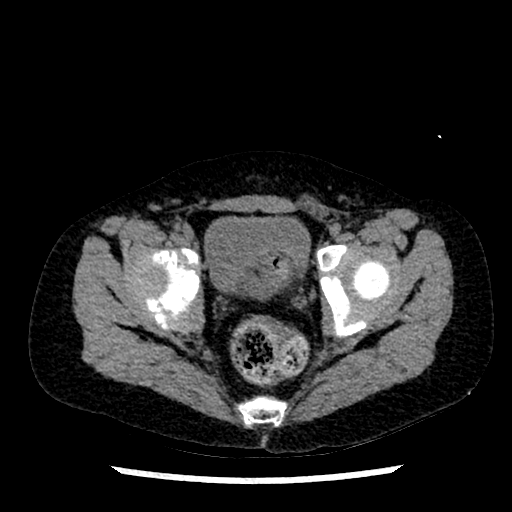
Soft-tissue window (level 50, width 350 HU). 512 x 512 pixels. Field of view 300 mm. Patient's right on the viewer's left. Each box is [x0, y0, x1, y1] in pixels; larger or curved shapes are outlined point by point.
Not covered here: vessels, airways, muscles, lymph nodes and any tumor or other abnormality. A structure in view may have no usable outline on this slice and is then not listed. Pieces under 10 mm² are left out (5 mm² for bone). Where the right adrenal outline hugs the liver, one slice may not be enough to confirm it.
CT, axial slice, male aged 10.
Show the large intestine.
Outline 274,252 282,254 291,261 292,274 289,281 283,288 274,292 265,301 247,297 242,288 242,277 244,273 246,271 256,273 257,262.
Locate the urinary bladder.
Outline 254,216 294,217 306,227 310,235 310,249 305,272 298,277 293,261 281,251 272,251 253,262 241,274 240,294 223,293 215,287 209,276 203,248 205,232 220,217.
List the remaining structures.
Rectum: outline 257,314 272,316 296,329 308,344 308,357 302,370 272,386 260,386 248,381 235,366 229,351 230,337 236,327
Left femoral head: outline 369,261 377,261 381,263 387,270 389,277 389,283 384,293 378,297 369,299 362,297 354,286 354,277 357,269 363,263
Other bones: outline 162,251 167,251 170,255 174,252 177,257 176,265 185,270 192,270 198,278 198,286 193,298 177,313 174,314 170,309 166,309 161,303 157,303 160,308 160,312 164,316 165,327 156,320 156,312 149,309 147,303 148,300 157,300 161,297 168,289 168,285 170,283 170,275 166,268 167,263 160,263 155,261 153,258 155,254; [182, 248, 197, 263]; outline 257,398 265,398 277,402 282,402 285,405 283,411 283,419 278,425 276,425 272,421 263,420 253,421 250,423 245,422 244,416 240,410 240,406 247,402 253,401; outline 340,245 345,247 345,251 341,255 337,264 327,271 321,269 317,255 318,251 328,246; outline 326,276 330,279 337,278 347,297 349,310 343,320 343,325 348,326 350,324 354,324 357,322 363,322 365,324 364,327 347,335 339,335 336,332 334,314 324,294 321,284 322,278
Skin surface: outline 252,150 313,156 366,176 404,196 444,202 468,221 481,243 489,272 493,342 481,375 461,401 399,431 359,445 306,453 269,453 177,441 74,409 43,389 30,363 28,329 42,269 61,234 89,212 182,166